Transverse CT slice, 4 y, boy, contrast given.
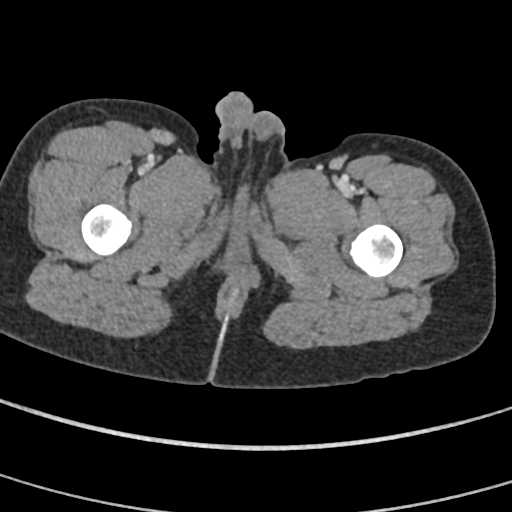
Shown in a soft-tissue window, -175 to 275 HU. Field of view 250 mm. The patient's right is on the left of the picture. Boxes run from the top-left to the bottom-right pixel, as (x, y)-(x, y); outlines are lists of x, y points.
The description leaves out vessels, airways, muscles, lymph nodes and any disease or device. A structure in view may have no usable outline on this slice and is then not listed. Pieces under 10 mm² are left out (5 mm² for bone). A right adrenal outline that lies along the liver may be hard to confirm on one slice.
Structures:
| Label | Position |
|---|---|
| Gonad (testis) | outline (260, 112) (266, 112) (275, 116) (275, 129) (271, 134) (266, 136) (259, 135) (254, 129) (254, 118) |
| Right proximal femur | outline (99, 204) (110, 206) (121, 212) (128, 218) (130, 226) (129, 233) (123, 243) (114, 252) (107, 255) (101, 255) (91, 249) (82, 234) (81, 226) (84, 216) |
| Left proximal femur | outline (375, 224) (382, 224) (391, 229) (398, 237) (402, 247) (401, 256) (397, 264) (382, 276) (374, 276) (368, 273) (354, 261) (352, 256) (352, 247) (355, 240) (364, 230) |
| Skin surface | outline (232, 94) (246, 97) (273, 115) (283, 128) (288, 148) (300, 156) (322, 152) (355, 134) (385, 133) (433, 146) (462, 169) (485, 212) (496, 263) (493, 321) (476, 349) (446, 365) (346, 387) (316, 391) (242, 392) (213, 387) (178, 387) (118, 377) (54, 359) (1, 337) (1, 168) (27, 131) (43, 116) (65, 104) (85, 99) (120, 98) (145, 101) (176, 112) (192, 125) (201, 142) (209, 147) (216, 136) (218, 107) (224, 98) |